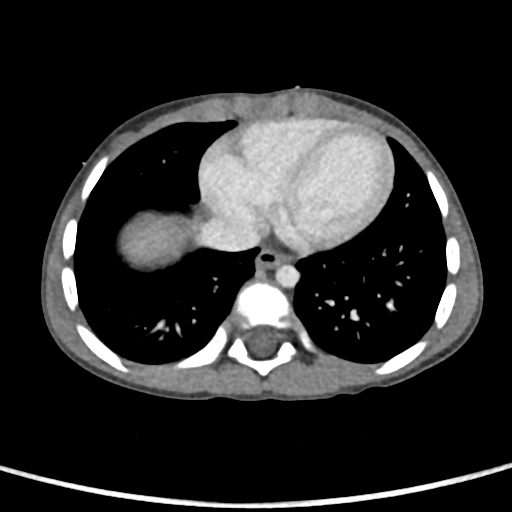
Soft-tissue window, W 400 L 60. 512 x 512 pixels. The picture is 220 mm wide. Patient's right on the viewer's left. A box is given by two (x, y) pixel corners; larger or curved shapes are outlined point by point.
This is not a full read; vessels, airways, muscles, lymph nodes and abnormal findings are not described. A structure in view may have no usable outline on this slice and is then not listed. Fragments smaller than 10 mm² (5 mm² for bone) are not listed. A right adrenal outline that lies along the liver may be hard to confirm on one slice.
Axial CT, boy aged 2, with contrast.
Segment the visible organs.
| Structure | Location |
|---|---|
| Vertebral canal | outline (260, 325) (269, 326) (277, 335) (277, 345) (272, 351) (268, 353) (257, 353) (250, 347) (249, 344) (250, 334) (256, 327) |
| Right lung | outline (217, 122) (231, 122) (232, 125) (206, 147) (199, 159) (197, 199) (182, 206) (142, 205) (117, 227) (111, 247) (116, 261) (123, 268) (141, 276) (162, 274) (204, 250) (235, 253) (255, 249) (253, 272) (241, 283) (229, 311) (202, 347) (187, 355) (157, 363) (130, 359) (111, 348) (96, 333) (80, 305) (74, 253) (82, 214) (105, 170) (130, 147) (175, 124) with a hole (163, 317) (167, 318) (170, 331) (163, 340) (159, 340) (159, 332) (151, 330); area 42.1 cm² |
| Left lung | outline (392, 142) (397, 143) (417, 165) (437, 205) (445, 239) (445, 281) (429, 326) (414, 342) (385, 359) (358, 361) (319, 345) (296, 312) (296, 288) (303, 277) (298, 263) (352, 242) (376, 221) (394, 190) (396, 160) with a hole (389, 296) (395, 300) (403, 316) (388, 313) (383, 301) with a hole (351, 307) (356, 307) (371, 324) (369, 328) (339, 318); area 32.8 cm² |
| Heart | outline (270, 118) (348, 123) (375, 130) (383, 137) (392, 160) (391, 186) (383, 206) (364, 228) (333, 247) (302, 256) (259, 234) (242, 233) (204, 208) (199, 167) (209, 147) (241, 125); area 38.2 cm² |
| Esophagus | (256, 249)-(283, 268) |
| Liver | outline (147, 214) (186, 218) (196, 228) (194, 237) (181, 254) (170, 263) (157, 268) (142, 268) (134, 265) (127, 259) (120, 247) (121, 235) (126, 225) (134, 218); area 5.9 cm² |
| Bone | (62, 268)-(77, 309); (63, 220)-(76, 257); outline (78, 326) (82, 326) (89, 331) (111, 351) (119, 359) (120, 363) (126, 369) (126, 371) (114, 367) (94, 353) (82, 339) (78, 331); (82, 158)-(106, 198); outline (220, 327) (225, 332) (225, 342) (216, 357) (211, 362) (192, 367) (178, 366) (181, 362) (202, 350) (213, 339); outline (237, 339) (239, 339) (242, 342) (246, 351) (246, 356) (254, 361) (268, 361) (276, 358) (278, 356) (280, 348) (286, 342) (292, 346) (294, 349) (294, 353) (290, 356) (289, 360) (274, 366) (263, 375) (255, 368) (242, 363) (235, 357) (229, 355) (228, 352); outline (257, 283) (267, 284) (276, 288) (284, 296) (288, 309) (287, 313) (282, 315) (278, 320) (280, 322) (284, 322) (286, 325) (282, 327) (268, 323) (257, 323) (252, 325) (248, 318) (238, 310) (238, 300) (240, 294) (246, 288); outline (420, 342) (425, 343) (425, 345) (422, 350) (411, 361) (388, 373) (377, 372) (377, 370) (392, 358); (428, 172)-(447, 215); (436, 284)-(456, 327); (448, 238)-(459, 273) |
| Body surface (skin) | outline (293, 87) (332, 90) (384, 109) (411, 131) (437, 163) (463, 210) (481, 265) (482, 306) (477, 323) (466, 341) (442, 361) (397, 383) (346, 395) (295, 401) (161, 397) (112, 383) (77, 364) (59, 347) (46, 324) (41, 302) (41, 272) (46, 242) (58, 208) (86, 161) (119, 126) (155, 106) (202, 94) (263, 92) |